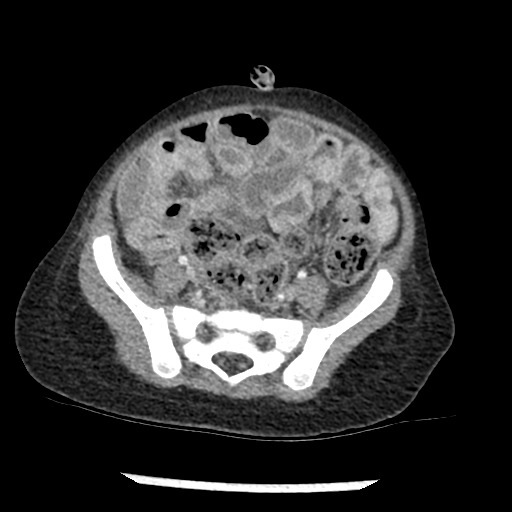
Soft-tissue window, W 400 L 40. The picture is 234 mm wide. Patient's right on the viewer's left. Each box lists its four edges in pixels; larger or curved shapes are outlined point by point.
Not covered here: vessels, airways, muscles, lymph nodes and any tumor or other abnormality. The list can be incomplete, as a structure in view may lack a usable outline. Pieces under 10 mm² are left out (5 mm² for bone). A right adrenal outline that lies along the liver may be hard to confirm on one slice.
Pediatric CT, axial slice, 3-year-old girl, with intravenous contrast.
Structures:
Small intestine: outline (231, 112) (250, 112) (266, 120) (279, 114) (290, 116) (310, 124) (318, 132) (334, 134) (345, 146) (355, 143) (364, 147) (371, 161) (387, 172) (393, 185) (399, 212) (395, 237) (385, 245) (379, 241) (374, 230) (372, 207) (362, 199) (351, 201) (338, 210) (329, 203) (303, 225) (289, 225) (277, 232) (255, 230) (246, 235) (215, 213) (197, 212) (189, 216) (180, 229) (180, 252) (154, 266) (148, 265) (128, 244) (120, 227) (116, 191) (122, 174) (134, 157) (162, 134) (191, 122)
Large intestine: outline (197, 215) (220, 218) (234, 227) (244, 239) (251, 234) (265, 232) (277, 240) (282, 231) (301, 226) (310, 239) (310, 252) (292, 261) (286, 287) (279, 299) (271, 305) (259, 306) (252, 298) (245, 270) (235, 259) (212, 263) (201, 273) (194, 266) (182, 245) (181, 236) (188, 221); outline (358, 201) (365, 202) (371, 210) (371, 224) (380, 250) (364, 275) (355, 284) (343, 287) (326, 278) (322, 263) (342, 210) (347, 205)
Rectum: outline (231, 260) (235, 261) (240, 266) (246, 278) (247, 291) (244, 297) (238, 300) (228, 300) (216, 297) (212, 295) (202, 284) (202, 277) (208, 268) (217, 263)
Skeleton: outline (103, 235) (109, 237) (114, 262) (129, 288) (147, 306) (153, 309) (163, 309) (171, 342) (181, 365) (179, 371) (172, 377) (163, 377) (154, 371) (142, 326) (98, 269) (92, 245) (97, 237); outline (175, 306) (191, 308) (206, 316) (220, 311) (243, 310) (256, 314) (263, 320) (296, 320) (302, 324) (302, 334) (291, 350) (281, 352) (283, 360) (275, 369) (249, 375) (232, 384) (213, 370) (190, 360) (185, 354) (184, 345) (189, 340) (178, 334) (172, 315) with a hole (204, 319) (220, 328) (237, 328) (249, 333) (266, 330) (276, 339) (276, 348) (265, 353) (259, 352) (248, 341) (249, 338) (239, 332) (223, 332) (219, 338) (204, 345) (194, 337) (196, 326) with a hole (221, 350) (244, 353) (253, 360) (254, 365) (228, 377) (211, 361) (211, 356); outline (382, 270) (387, 273) (391, 280) (390, 290) (385, 299) (374, 310) (334, 339) (323, 355) (310, 385) (302, 389) (293, 389) (286, 384) (283, 379) (284, 371) (303, 351) (311, 330) (331, 326) (346, 317) (370, 291) (378, 273)
Outer skin contour: outline (229, 84) (263, 93) (274, 87) (296, 86) (321, 92) (339, 101) (363, 119) (386, 143) (416, 192) (433, 267) (451, 311) (453, 334) (447, 350) (419, 392) (406, 408) (391, 418) (358, 429) (297, 441) (250, 439) (159, 427) (104, 415) (51, 391) (32, 375) (21, 355) (15, 334) (15, 318) (24, 288) (39, 262) (63, 232) (100, 166) (134, 130) (169, 104) (198, 90)